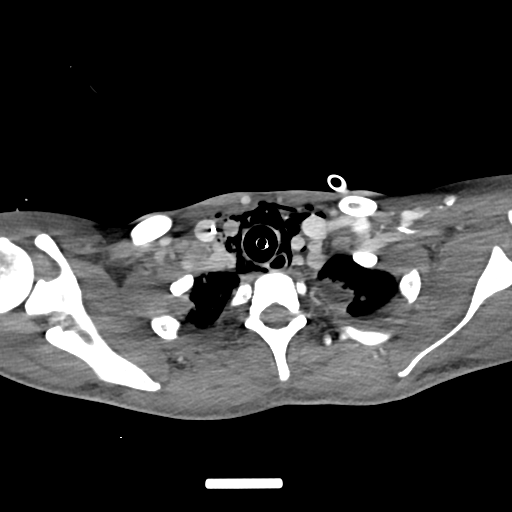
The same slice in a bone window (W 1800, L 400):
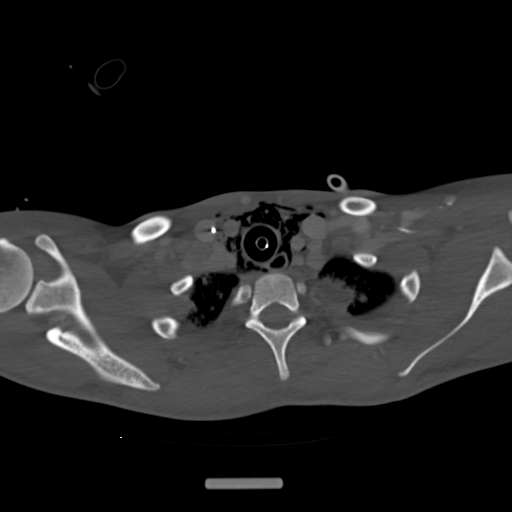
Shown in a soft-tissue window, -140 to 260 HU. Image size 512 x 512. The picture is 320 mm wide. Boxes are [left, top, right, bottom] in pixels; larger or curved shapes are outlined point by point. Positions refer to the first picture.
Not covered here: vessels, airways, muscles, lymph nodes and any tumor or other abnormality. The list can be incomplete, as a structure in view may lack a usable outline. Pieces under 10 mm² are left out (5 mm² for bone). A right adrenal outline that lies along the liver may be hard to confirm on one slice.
CT, axial slice, boy, 16 years old, contrast given.
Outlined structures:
| Structure | Location |
|---|---|
| Right lung | [190, 272, 239, 327]; [237, 202, 271, 271] |
| Spinal canal | [264, 303, 287, 327] |
| Esophagus | [268, 254, 286, 270] |
| Left lung | outline 335,254 345,254 364,268 389,273 397,283 396,293 387,303 374,312 363,316 352,315 348,311 348,306 353,297 352,291 344,287 339,281 327,277 319,277 319,272 324,264 |
| Bones | outline 40,234 51,238 67,262 81,292 84,311 98,335 113,352 158,383 158,389 144,390 106,381 84,360 50,343 46,332 54,326 60,326 64,331 74,330 88,344 93,340 68,313 62,319 56,319 62,314 57,311 28,314 25,304 29,294 1,313 1,237 22,249 31,260 33,280 30,293 38,280 49,281 61,273 60,265 36,245 35,239; [131, 216, 171, 245]; [151, 316, 178, 339]; [170, 274, 193, 296]; outline 273,271 289,277 294,287 299,282 305,287 303,293 297,290 296,293 299,304 298,312 305,317 306,322 287,343 285,361 289,375 285,380 280,379 274,354 269,344 256,331 245,325 250,315 252,297 250,296 239,304 232,303 241,285 249,285 253,296 256,280 with a hole 275,301 298,315 287,326 280,329 269,328 259,319 260,312; [339, 195, 376, 216]; outline 347,327 351,327 364,332 378,332 386,334 387,338 379,343 368,345 348,335 343,338 342,335 346,332 345,329; [353, 249, 377, 267]; outline 495,246 499,247 510,261 510,284 484,299 472,316 459,329 421,357 406,375 400,376 398,374 399,372 404,370 419,353 443,338 465,317 478,280 486,268; [400, 269, 420, 302] |
| Skin surface | outline 501,174 510,174 511,177 511,359 508,363 473,371 385,403 283,405 225,419 180,419 144,413 43,391 1,377 1,212 48,211 102,224 121,225 152,212 180,208 234,192 266,194 316,190 342,193 347,189 400,195 |